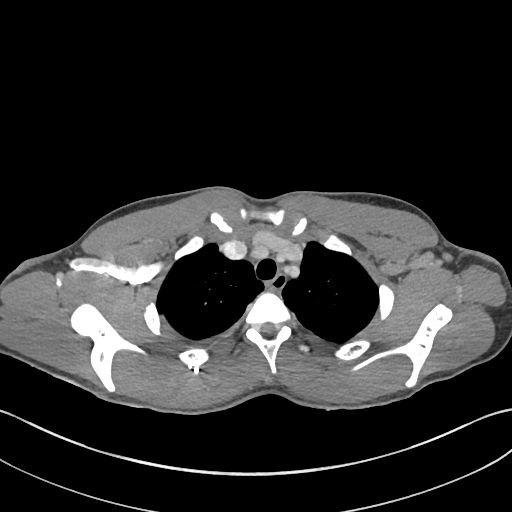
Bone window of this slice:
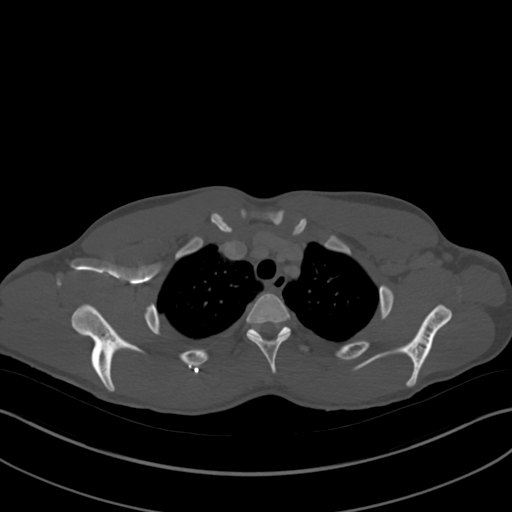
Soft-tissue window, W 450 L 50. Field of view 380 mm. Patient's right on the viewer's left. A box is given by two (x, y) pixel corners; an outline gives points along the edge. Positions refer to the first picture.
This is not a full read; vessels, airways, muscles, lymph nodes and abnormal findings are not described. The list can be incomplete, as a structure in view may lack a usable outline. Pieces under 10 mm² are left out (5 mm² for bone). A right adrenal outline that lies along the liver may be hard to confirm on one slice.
CT, axial slice, 15 y, male, with contrast.
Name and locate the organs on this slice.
The spinal canal is at (260, 322)-(275, 336). The right lung is at outline (209, 244) (214, 244) (228, 260) (248, 262) (254, 278) (263, 288) (226, 329) (194, 339) (175, 328) (158, 311) (156, 303) (172, 267) (181, 258); about 36.2 cm² on this slice. Left lung: outline (310, 242) (352, 258) (377, 287) (378, 300) (373, 315) (364, 327) (344, 341) (330, 341) (317, 335) (305, 327) (284, 302) (284, 287) (300, 275) (304, 250); about 35.1 cm² on this slice. Esophagus at (268, 274)-(286, 291); about 1.2 cm² on this slice. Skeleton: outline (83, 304) (93, 306) (123, 339) (142, 350) (142, 352) (139, 352) (130, 349) (119, 349) (113, 354) (110, 370) (111, 380) (114, 385) (113, 391) (110, 391) (103, 384) (91, 365) (90, 356) (94, 341) (89, 336) (83, 336) (78, 333) (71, 325) (72, 314); (144, 303)-(159, 334); outline (196, 236) (201, 238) (203, 241) (201, 246) (194, 251) (186, 253) (176, 258) (175, 254); outline (191, 349) (202, 349) (205, 351) (207, 355) (207, 359) (199, 365) (199, 370) (196, 374) (193, 371) (194, 367) (192, 366) (189, 368) (187, 364) (180, 358) (180, 354); outline (215, 212) (219, 214) (231, 228) (230, 232) (222, 231) (212, 222) (210, 218) (211, 215); (237, 210)-(283, 224); outline (265, 293) (271, 293) (278, 297) (289, 314) (288, 319) (276, 324) (271, 321) (265, 321) (256, 325) (258, 333) (267, 341) (274, 340) (284, 326) (287, 326) (290, 329) (289, 336) (277, 349) (274, 362) (275, 372) (271, 370) (267, 358) (259, 347) (246, 335) (246, 332) (255, 325) (246, 321) (249, 311) (256, 300); (293, 218)-(306, 234); (300, 346)-(308, 355); outline (332, 235) (345, 244) (349, 248) (350, 253) (327, 247) (324, 244); (336, 340)-(369, 359); outline (438, 304) (442, 304) (448, 308) (451, 311) (452, 316) (449, 321) (436, 332) (429, 353) (424, 360) (413, 385) (406, 385) (406, 382) (413, 370) (413, 362) (405, 353) (389, 353) (354, 369) (358, 364) (376, 354) (393, 350) (408, 343) (416, 334) (424, 318); (379, 285)-(393, 319). Outer skin contour: outline (217, 186) (257, 198) (296, 191) (366, 192) (390, 196) (415, 206) (449, 241) (490, 256) (508, 275) (511, 283) (510, 342) (490, 359) (385, 405) (320, 409) (279, 395) (266, 394) (225, 409) (197, 414) (170, 413) (107, 401) (0, 352) (0, 282) (17, 266) (64, 248) (97, 220) (127, 204).